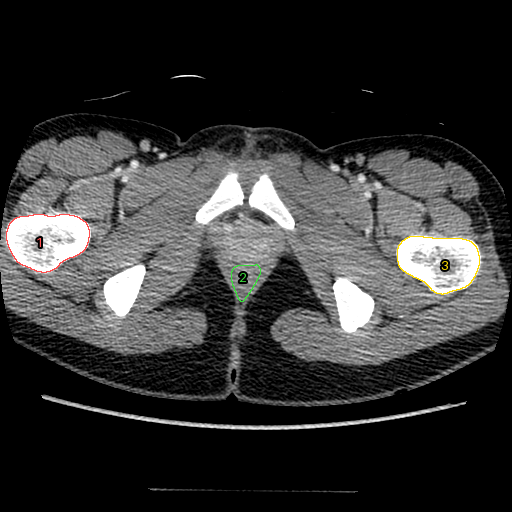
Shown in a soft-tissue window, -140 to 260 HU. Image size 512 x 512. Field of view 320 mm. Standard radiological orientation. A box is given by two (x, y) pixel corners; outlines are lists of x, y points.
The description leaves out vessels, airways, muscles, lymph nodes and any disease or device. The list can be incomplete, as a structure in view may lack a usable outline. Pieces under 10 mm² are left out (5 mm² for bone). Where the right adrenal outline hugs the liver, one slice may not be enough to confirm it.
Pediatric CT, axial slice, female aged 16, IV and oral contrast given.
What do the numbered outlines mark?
1: upper right femur
2: rectum
3: upper left femur
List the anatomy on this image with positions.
| Structure | Location |
|---|---|
| Upper right femur | outline (33, 214) (48, 216) (69, 214) (85, 221) (89, 229) (85, 249) (46, 272) (36, 271) (17, 262) (8, 247) (6, 231) (14, 218) |
| Rectum | (231, 264)-(260, 301) |
| Upper left femur | outline (409, 236) (462, 238) (471, 241) (476, 246) (479, 255) (479, 265) (471, 282) (460, 289) (441, 294) (434, 292) (423, 281) (403, 271) (398, 265) (397, 248) (401, 241) |
| Remaining bones | (103, 265)-(145, 316); outline (230, 172) (235, 173) (237, 175) (236, 180) (243, 193) (242, 203) (236, 204) (221, 212) (207, 223) (198, 222) (195, 218) (196, 213) (211, 198) (222, 180); outline (264, 174) (272, 183) (277, 196) (292, 217) (294, 221) (293, 229) (287, 229) (282, 227) (268, 214) (250, 205) (249, 197) (252, 193) (253, 187) (260, 177); (333, 278)-(374, 332) |
| Body surface (skin) | outline (75, 112) (140, 120) (181, 136) (210, 126) (234, 124) (282, 128) (320, 146) (395, 134) (427, 134) (459, 144) (495, 177) (510, 214) (510, 298) (494, 345) (479, 359) (425, 385) (380, 399) (316, 407) (263, 405) (233, 398) (190, 401) (142, 395) (100, 383) (31, 351) (16, 339) (1, 298) (1, 213) (14, 172) (33, 131) (50, 118) |